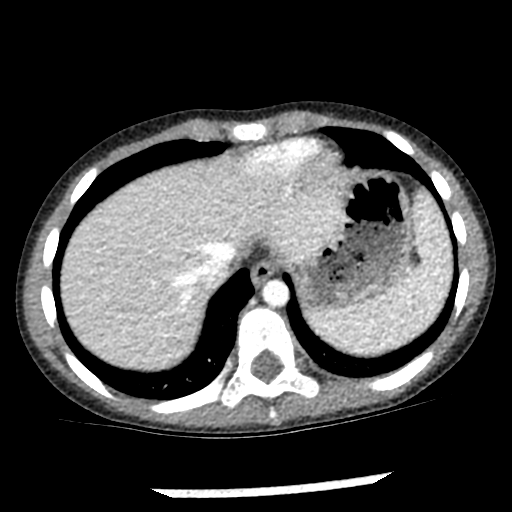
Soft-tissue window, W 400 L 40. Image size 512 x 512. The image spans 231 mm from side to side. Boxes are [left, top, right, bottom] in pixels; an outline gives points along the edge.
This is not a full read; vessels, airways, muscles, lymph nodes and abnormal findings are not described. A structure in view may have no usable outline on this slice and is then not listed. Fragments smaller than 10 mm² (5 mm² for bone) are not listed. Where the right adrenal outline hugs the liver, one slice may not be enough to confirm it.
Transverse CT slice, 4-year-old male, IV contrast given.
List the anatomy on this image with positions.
[{"structure": "right lung", "location": ["outline 175,140 219,142 223,145 223,149 218,153 172,161 144,171 96,201 73,226 65,242 56,277 54,269 60,236 74,207 92,183 111,166 153,146", "outline 241,270 247,272 253,290 237,312 233,344 217,374 202,387 184,395 155,397 117,389 84,364 63,333 60,314 81,349 106,366 120,372 145,376 173,372 198,349 211,300"]},
{"structure": "liver", "location": ["outline 228,150 232,151 230,172 238,192 265,217 280,215 297,206 343,168 345,190 332,235 309,253 286,264 270,259 263,245 243,257 229,240 198,242 196,249 205,261 176,273 172,278 175,287 204,280 212,290 205,304 197,338 188,354 177,364 158,371 129,369 105,361 79,340 62,302 62,267 76,228 96,206 135,180 170,166 214,158"]},
{"structure": "heart", "location": ["outline 305,134 318,134 338,147 341,161 337,169 325,183 295,205 271,215 259,211 236,182 233,172 235,155 250,146"]},
{"structure": "spinal canal", "location": ["outline 262,350 268,350 275,353 280,358 282,363 281,371 276,378 270,382 263,382 259,380 251,372 250,363 252,359"]},
{"structure": "esophagus", "location": ["outline 260,260 269,260 272,262 275,268 275,273 256,287 251,281 250,270 253,265"]},
{"structure": "left lung", "location": ["outline 292,301 294,301 297,305 297,309 303,323 320,342 334,352 353,359 353,364 356,367 358,366 356,361 362,361 364,363 363,367 368,373 365,375 347,375 332,371 321,365 306,350 292,327 290,316 288,314 288,306", "outline 326,128 349,128 377,134 408,156 423,171 430,181 431,188 416,176 402,169 367,167 359,163 349,164 347,162 348,155 343,147 324,131", "outline 450,297 450,306 445,323 432,341 428,343 420,351 414,354 408,352 407,354 410,357 399,365 393,366 393,359 390,359 388,364 384,364 382,362 384,358 387,358 401,350 404,350 421,338 437,322 447,306"]},
{"structure": "stomach", "location": ["outline 354,171 384,172 402,184 410,206 409,262 402,275 378,293 332,309 308,308 299,296 295,262 319,249 336,233 348,174"]},
{"structure": "spleen", "location": ["outline 420,186 426,188 437,204 451,241 453,271 444,305 427,329 397,349 374,357 356,357 340,351 312,330 303,313 306,310 338,310 373,298 394,286 418,265 420,254 415,240 413,200"]},
{"structure": "bones", "location": ["[41, 286, 55, 326]", "[43, 228, 58, 266]", "outline 66,354 73,356 93,374 99,380 111,397 101,394 84,382 70,367 66,358", "[70, 169, 96, 202]", "outline 220,375 221,376 218,381 221,384 221,388 215,400 188,410 170,413 158,412 152,409 153,406 163,402 182,398 193,394 208,386", "outline 255,309 268,309 281,318 293,346 294,367 302,376 316,383 318,389 315,395 307,397 289,390 272,397 249,393 233,406 224,404 221,397 239,365 241,321 248,312 with a hole 266,347 277,354 285,366 269,384 250,373 252,359", "[233, 124, 265, 139]", "outline 428,352 431,352 432,355 429,361 422,369 405,383 392,389 386,390 374,389 371,386 373,382 394,374", "[386, 132, 413, 153]", "[431, 171, 450, 199]", "[452, 212, 466, 243]", "[455, 269, 468, 315]"]},
{"structure": "skin surface", "location": ["outline 297,101 341,103 397,119 432,140 463,172 487,217 495,255 489,306 467,350 428,387 394,407 360,419 273,435 181,434 149,429 96,415 63,394 30,355 16,314 16,280 24,244 40,207 54,185 97,144 140,122 185,110 243,110"]}]